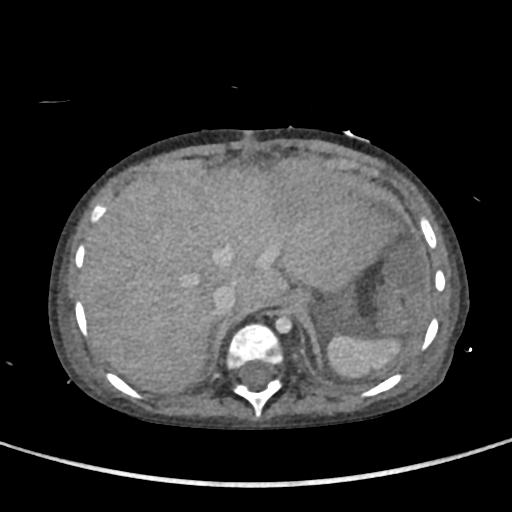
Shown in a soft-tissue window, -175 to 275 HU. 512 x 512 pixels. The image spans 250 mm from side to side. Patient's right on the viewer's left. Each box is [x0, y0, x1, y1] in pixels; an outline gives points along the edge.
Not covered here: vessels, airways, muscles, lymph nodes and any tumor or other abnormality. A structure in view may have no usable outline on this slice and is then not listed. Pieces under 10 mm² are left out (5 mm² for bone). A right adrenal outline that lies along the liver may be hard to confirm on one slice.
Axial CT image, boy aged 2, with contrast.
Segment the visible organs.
Liver: outline 200,169 268,170 339,184 360,192 389,214 400,225 401,233 381,255 335,291 315,287 282,269 289,288 286,294 237,309 234,288 230,285 217,287 212,293 212,302 220,317 207,334 201,378 186,389 160,393 136,385 115,368 97,361 92,353 86,311 79,295 86,241 90,230 138,177 154,172; area 104.0 cm². The vertebral canal is at [240, 360, 270, 389]. Esophagus at [289, 288, 313, 304]. Spleen at [327, 335, 401, 378]; area 5.7 cm². The stomach is at [341, 284, 354, 319]. The large bowel is at outline 410,233 415,233 419,238 426,261 425,327 417,334 388,336 378,330 374,318 383,274 383,260 387,251; area 10.6 cm². Bone at [75, 246, 84, 266]; [76, 302, 86, 334]; [92, 206, 105, 220]; [107, 374, 139, 397]; [228, 325, 281, 367]; outline 275,380 278,381 280,386 263,403 258,415 256,414 256,409 253,404 248,399 235,391 235,389 238,386 244,386 249,392 262,392 268,387 268,384 270,382; [363, 375, 400, 395]; [421, 219, 435, 247]; [422, 319, 437, 348]; [435, 271, 444, 290]. Body surface (skin): outline 212,128 328,130 378,146 402,162 427,187 443,209 457,239 468,290 467,315 455,352 443,378 428,393 386,415 350,423 293,429 204,429 152,423 125,415 93,399 68,376 50,332 48,287 54,253 70,213 99,177 133,152 165,138.